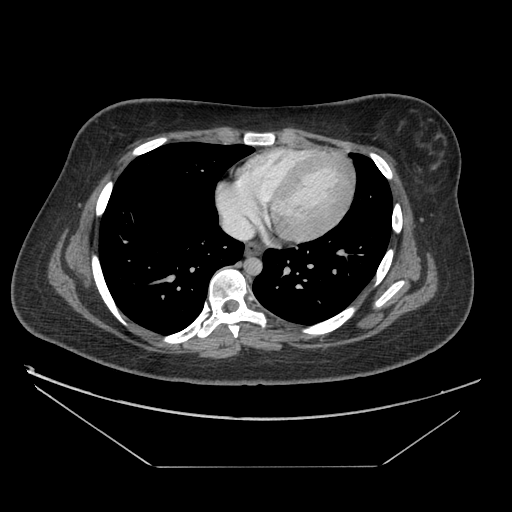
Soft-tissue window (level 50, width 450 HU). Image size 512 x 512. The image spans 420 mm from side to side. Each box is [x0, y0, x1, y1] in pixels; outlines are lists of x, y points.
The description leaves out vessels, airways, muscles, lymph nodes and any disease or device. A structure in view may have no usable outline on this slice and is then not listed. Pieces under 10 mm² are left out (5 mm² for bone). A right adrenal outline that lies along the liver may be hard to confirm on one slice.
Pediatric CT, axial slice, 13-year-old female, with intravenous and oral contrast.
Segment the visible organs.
[{"structure": "right breast", "location": ["outline 144,99 205,102 215,108 216,120 206,128 162,132 145,137 101,167 83,165 73,159 71,145 91,118 115,104"]},
{"structure": "right lung", "location": ["outline 178,142 223,146 243,144 251,147 252,151 228,167 213,190 217,224 228,236 243,244 243,253 234,263 223,265 211,275 197,316 182,329 163,334 140,325 116,304 100,263 100,222 114,185 126,167 147,152 with a hole 170,273 176,275 171,283 146,284"]},
{"structure": "heart", "location": ["outline 276,146 345,154 355,174 352,197 342,217 322,234 282,247 267,245 257,237 241,240 226,232 220,224 215,201 218,182 233,179 230,170 234,165"]},
{"structure": "spinal canal", "location": ["[227, 299, 238, 310]"]},
{"structure": "esophagus", "location": ["[245, 242, 261, 256]"]},
{"structure": "left lung", "location": ["outline 353,154 369,158 389,186 391,229 387,247 373,276 347,306 309,325 289,321 266,308 252,290 252,284 264,266 262,257 270,248 296,250 300,244 321,237 340,222 349,210 356,190 with a hole 342,247 351,254 347,260 335,254 with a hole 307,263 314,266 310,270 305,266 with a hole 286,265 290,267 291,271 286,276 282,276 282,270 with a hole 297,283 303,286 302,290 294,287"]},
{"structure": "left breast", "location": ["outline 379,95 398,95 425,102 448,124 459,156 457,182 450,191 438,195 418,193 406,185 396,162 385,150 310,131 300,121 300,111 307,106"]},
{"structure": "bones", "location": ["outline 94,257 97,258 107,290 118,314 124,323 119,320 110,310 99,292 92,270 92,259", "outline 110,182 111,191 109,197 103,211 98,214 96,212 97,200 101,191", "outline 158,138 164,138 165,140 161,144 148,151 139,154 134,153 134,150 137,147 146,142", "outline 225,269 236,270 243,276 246,286 243,300 248,309 263,314 264,325 247,320 234,322 232,324 239,327 238,334 234,337 228,327 229,324 220,323 205,337 199,337 196,333 183,342 170,343 166,341 165,339 168,336 180,332 189,326 200,315 205,303 209,310 204,314 203,320 206,321 211,317 210,283 216,274 with a hole 228,299 234,299 239,303 239,307 230,313 223,312 221,309 222,304", "[244, 133, 273, 144]", "outline 349,308 353,311 351,315 343,323 331,331 322,334 310,334 304,331 336,316", "outline 371,154 379,156 387,164 391,170 391,177 389,178 382,173 372,158", "outline 389,250 391,250 392,252 391,263 385,275 377,284 376,281 378,267", "outline 401,281 403,282 403,284 400,288 384,303 380,306 377,306 376,302 383,294 393,284", "[392, 204, 402, 231]"]},
{"structure": "skin surface", "location": ["outline 370,94 403,94 423,100 447,121 459,146 461,168 457,202 473,265 473,298 461,327 436,350 398,369 348,381 285,387 206,387 157,381 109,369 37,337 17,318 10,287 20,249 62,170 76,134 100,110 117,102 138,98 173,98 240,106 301,106"]}]